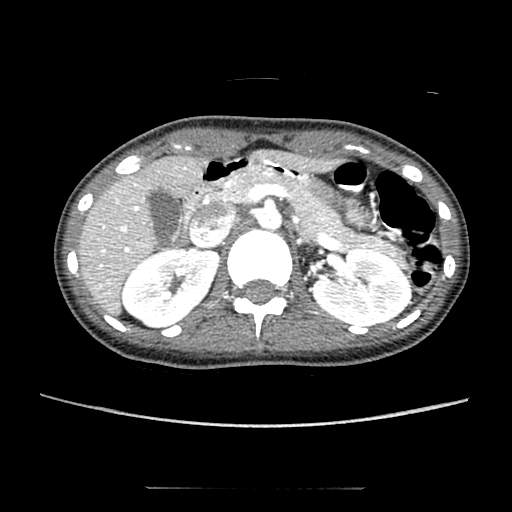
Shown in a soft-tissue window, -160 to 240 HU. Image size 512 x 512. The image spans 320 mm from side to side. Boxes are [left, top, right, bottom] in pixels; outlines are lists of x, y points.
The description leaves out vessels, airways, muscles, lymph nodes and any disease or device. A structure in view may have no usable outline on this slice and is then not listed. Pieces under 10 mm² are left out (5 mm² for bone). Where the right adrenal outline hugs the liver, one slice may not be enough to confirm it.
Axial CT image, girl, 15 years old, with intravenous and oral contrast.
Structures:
- Vertebral canal: [245, 279, 276, 303]
- Liver: outline 167,156 198,157 201,160 199,178 193,188 181,197 160,187 145,191 154,246 123,278 118,294 119,314 113,315 96,302 82,274 80,239 85,220 112,184; outline 263,149 282,150 320,160 334,160 345,158 346,159 342,163 328,171 307,172 256,154 257,151
- Gallbladder: [146, 189, 181, 249]
- Stomach: outline 242,156 260,158 313,176 361,202 371,212 369,230 347,224 335,206 297,181 258,169 245,169 238,172 217,191 210,191 192,207 186,208 182,205 182,200 200,182 207,159 233,160
- Pancreas: outline 245,171 259,171 291,180 335,209 341,222 348,229 364,236 380,238 404,250 415,263 410,277 391,257 379,249 360,246 343,251 340,248 342,242 324,232 319,232 311,241 303,240 295,228 301,222 301,218 288,189 280,183 254,184 247,193 248,201 244,203 209,196 220,192 229,181
- Duodenum: outline 185,210 190,210 192,212 187,225 186,242 180,246 179,241 181,234 182,217
- Large bowel: [330, 160, 371, 196]; outline 383,167 393,170 409,181 427,200 437,216 434,244 441,251 442,263 435,282 424,293 417,291 410,282 418,263 407,248 405,239 386,229 380,221 374,183
- Right kidney: outline 182,248 212,250 219,254 209,288 200,301 174,323 162,327 148,326 125,308 122,300 124,284 130,272 148,256
- Left kidney: outline 360,248 375,250 390,259 403,273 410,287 409,301 397,314 370,326 355,325 334,317 319,305 313,293 314,284 322,278 347,284 362,284 364,282 346,264 348,253
- Bone: [68, 252, 77, 272]; [78, 194, 91, 210]; [105, 316, 125, 331]; [116, 156, 138, 173]; [162, 325, 180, 336]; outline 256,230 276,236 286,245 289,251 291,272 287,281 282,285 279,286 269,280 258,278 238,286 228,272 228,255 232,245 242,235; outline 277,297 282,298 285,301 285,305 282,311 279,314 266,314 261,322 261,326 258,332 256,331 254,317 250,313 241,313 237,311 234,307 234,301 237,298 246,298 256,305 262,305 267,303 271,299; [348, 146, 353, 148]; [350, 326, 366, 333]; [359, 148, 365, 152]; [398, 311, 419, 327]; [403, 166, 421, 181]; [438, 202, 449, 219]; [444, 256, 455, 276]
- Body surface (skin): outline 204,115 341,120 380,132 423,158 457,199 469,242 465,283 442,321 408,349 376,361 341,367 254,365 178,369 126,359 95,339 68,307 56,277 54,242 62,210 77,184 113,150 167,122